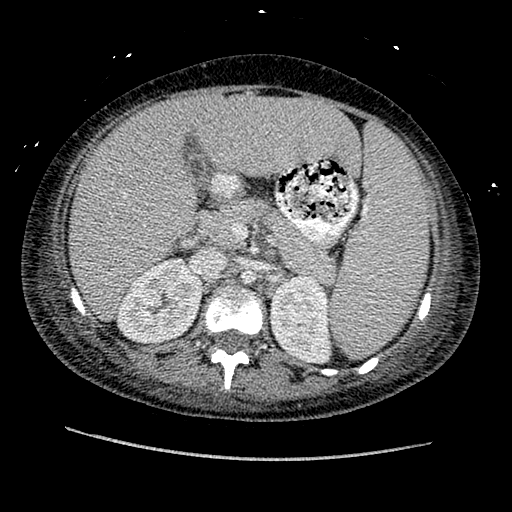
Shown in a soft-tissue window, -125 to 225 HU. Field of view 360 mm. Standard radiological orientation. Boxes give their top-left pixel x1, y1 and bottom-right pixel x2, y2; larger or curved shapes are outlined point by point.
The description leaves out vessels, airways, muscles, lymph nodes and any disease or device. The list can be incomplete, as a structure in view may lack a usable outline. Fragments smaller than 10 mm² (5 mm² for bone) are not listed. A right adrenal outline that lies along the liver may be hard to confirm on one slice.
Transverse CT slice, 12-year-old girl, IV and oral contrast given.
Anatomy:
- Spinal canal: x1=216 y1=328 x2=247 y2=353
- Liver: outline [206, 93, 306, 98, 333, 106, 353, 124, 359, 136, 360, 177, 355, 178, 332, 155, 298, 161, 270, 178, 253, 178, 235, 170, 217, 172, 200, 138, 193, 132, 187, 133, 182, 141, 181, 157, 197, 195, 195, 214, 172, 249, 134, 277, 118, 304, 114, 318, 109, 322, 101, 321, 79, 291, 68, 260, 70, 213, 84, 168, 101, 142, 130, 115, 163, 100]
- Gallbladder: outline [188, 134, 193, 134, 199, 139, 201, 148, 212, 170, 211, 176, 207, 183, 206, 193, 202, 198, 199, 195, 184, 163, 184, 140]
- Spleen: outline [366, 120, 389, 128, 419, 168, 429, 218, 430, 259, 423, 292, 410, 318, 383, 347, 355, 362, 343, 356, 332, 340, 329, 303, 346, 239, 361, 213, 362, 124]
- Stomach: x1=209 y1=171 x2=248 y2=204; outline [325, 157, 336, 159, 348, 170, 355, 182, 359, 201, 338, 241, 328, 249, 321, 249, 281, 215, 275, 200, 275, 185, 278, 175, 287, 168]
- Pancreas: outline [251, 198, 256, 198, 272, 207, 314, 246, 336, 260, 337, 272, 331, 287, 291, 270, 282, 258, 276, 238, 262, 221, 230, 223, 211, 233, 202, 233, 200, 216, 203, 212]
- Duodenum: outline [194, 220, 197, 226, 199, 238, 190, 249, 185, 250, 181, 247, 180, 242, 189, 231]
- Right kidney: outline [170, 258, 181, 258, 201, 280, 202, 293, 195, 318, 187, 330, 175, 338, 156, 343, 135, 342, 127, 338, 118, 326, 120, 305, 142, 273]
- Left kidney: outline [295, 277, 309, 278, 325, 292, 328, 329, 333, 351, 327, 361, 311, 363, 293, 356, 278, 343, 272, 331, 270, 305, 274, 292, 281, 284]
- Bones: x1=72 y1=289 x2=84 y2=313; x1=206 y1=296 x2=262 y2=334; outline [219, 349, 223, 350, 229, 355, 233, 355, 239, 351, 242, 351, 248, 357, 247, 363, 245, 364, 239, 362, 234, 367, 230, 385, 227, 389, 224, 385, 224, 367, 222, 363, 219, 361, 213, 362, 211, 360, 212, 354]; x1=322 y1=369 x2=336 y2=375; x1=358 y1=358 x2=377 y2=373; x1=419 y1=294 x2=430 y2=319
- Skin surface: outline [240, 54, 279, 54, 309, 60, 377, 90, 403, 109, 428, 136, 447, 163, 469, 205, 479, 247, 479, 287, 473, 315, 463, 338, 449, 358, 431, 374, 363, 409, 307, 421, 246, 423, 189, 417, 148, 407, 101, 389, 73, 372, 50, 350, 28, 312, 20, 273, 24, 231, 42, 177, 65, 141, 95, 112, 145, 82, 200, 62]